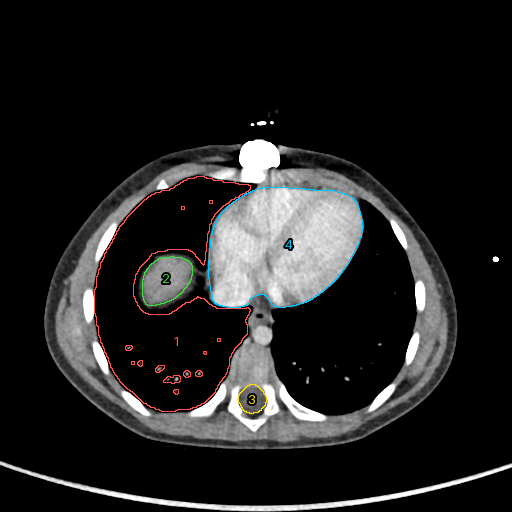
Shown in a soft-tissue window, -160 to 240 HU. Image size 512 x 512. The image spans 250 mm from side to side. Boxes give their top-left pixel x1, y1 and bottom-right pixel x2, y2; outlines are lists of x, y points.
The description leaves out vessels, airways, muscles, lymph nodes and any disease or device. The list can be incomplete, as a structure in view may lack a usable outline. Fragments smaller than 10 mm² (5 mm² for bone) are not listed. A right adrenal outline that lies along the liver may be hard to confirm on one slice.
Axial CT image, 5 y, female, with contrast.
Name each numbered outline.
1: right lung
2: liver
3: spinal canal
4: heart
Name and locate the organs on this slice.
The right lung is at outline [196, 176, 248, 184, 250, 189, 214, 215, 207, 234, 203, 265, 187, 249, 152, 253, 135, 275, 133, 295, 139, 307, 149, 314, 168, 314, 197, 296, 217, 308, 248, 307, 250, 311, 245, 320, 247, 334, 231, 354, 225, 376, 204, 403, 190, 409, 161, 411, 143, 403, 119, 381, 110, 367, 98, 335, 94, 289, 100, 262, 126, 217, 151, 194, 168, 190]. Liver: x1=142 y1=256 x2=192 y2=305. Heart at outline [262, 187, 328, 189, 351, 196, 362, 219, 359, 242, 338, 277, 306, 302, 277, 307, 265, 295, 259, 294, 244, 306, 218, 305, 212, 300, 208, 278, 212, 229, 229, 204]. The spinal canal is at x1=238 y1=384 x2=266 y2=413. Esophagus at x1=252 y1=309 x2=269 y2=323. Left lung: outline [363, 202, 371, 205, 387, 221, 407, 258, 413, 280, 415, 318, 403, 361, 393, 378, 367, 404, 344, 413, 323, 413, 297, 401, 276, 371, 271, 345, 276, 321, 273, 312, 306, 304, 342, 277, 364, 237]. The bones are at x1=84 y1=291 x2=93 y2=320; x1=94 y1=344 x2=107 y2=370; x1=96 y1=226 x2=115 y2=257; x1=123 y1=393 x2=147 y2=414; x1=193 y1=386 x2=225 y2=415; outline [234, 389, 237, 389, 237, 403, 241, 410, 241, 415, 249, 420, 263, 419, 263, 422, 256, 429, 253, 430, 248, 427, 230, 411, 229, 405, 232, 392]; x1=242 y1=168 x2=264 y2=182; x1=264 y1=386 x2=277 y2=415; outline [281, 388, 283, 388, 298, 404, 320, 414, 322, 418, 319, 420, 310, 420, 301, 419, 297, 417, 281, 398]; x1=371 y1=386 x2=393 y2=409; x1=392 y1=223 x2=405 y2=245; x1=406 y1=335 x2=418 y2=361; x1=416 y1=283 x2=425 y2=308. The skin surface is at outline [256, 139, 347, 160, 372, 175, 397, 199, 431, 243, 449, 279, 457, 321, 453, 355, 439, 383, 421, 402, 369, 435, 341, 447, 312, 451, 233, 452, 155, 443, 101, 411, 58, 368, 48, 348, 44, 329, 50, 282, 62, 254, 81, 225, 99, 203, 135, 171, 180, 150].